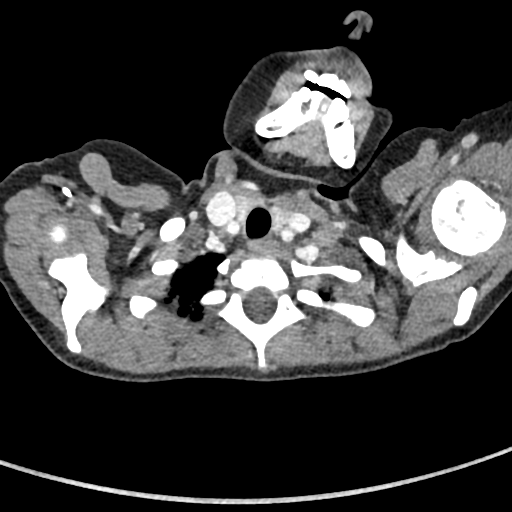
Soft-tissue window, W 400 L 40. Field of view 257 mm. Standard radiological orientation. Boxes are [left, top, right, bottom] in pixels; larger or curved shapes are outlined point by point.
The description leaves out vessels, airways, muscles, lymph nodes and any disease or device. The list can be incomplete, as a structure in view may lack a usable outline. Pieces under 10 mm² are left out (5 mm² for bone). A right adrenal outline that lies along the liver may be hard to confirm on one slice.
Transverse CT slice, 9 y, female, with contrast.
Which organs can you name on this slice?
Vertebral canal, right lung and esophagus.
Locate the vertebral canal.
Outline 259,286 267,288 272,293 276,304 276,311 274,315 263,323 253,321 246,314 244,310 243,301 244,297 251,289.
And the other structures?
- Right lung: outline 210,254 217,255 220,257 220,261 215,264 215,271 213,273 211,271 209,272 211,275 211,282 209,286 206,287 205,290 199,296 194,296 190,291 192,287 192,285 190,284 187,287 187,297 190,300 189,302 184,303 182,301 182,294 176,290 176,286 174,284 178,273 192,266 198,267 200,265 198,263 198,260
- Esophagus: outline 268,237 273,237 280,242 281,247 278,253 256,253 247,248 247,244 249,242 263,241
- Bone: outline 81,253 86,257 86,268 89,275 99,286 106,290 106,293 101,304 94,310 88,309 76,324 75,336 80,345 80,350 75,352 67,345 67,331 61,312 67,288 60,280 49,273 49,269 54,260 73,257; [51, 226, 65, 241]; outline 134,295 148,297 155,302 155,305 148,310 143,317 137,317 131,312 130,301; [152, 259, 177, 275]; outline 173,218 181,218 184,221 184,229 174,239 170,241 164,241 160,236 160,229 168,220; [201, 290, 225, 304]; [218, 259, 229, 274]; outline 234,293 238,294 241,298 242,309 245,316 255,324 264,324 271,319 277,309 279,297 284,294 290,298 294,306 304,316 279,330 266,342 263,349 265,364 263,366 259,365 257,348 254,343 219,314; outline 265,258 274,260 281,268 288,281 288,284 285,288 273,292 264,285 257,285 251,289 244,290 232,284 232,274 242,266 242,263 245,260; outline 302,87 320,92 331,101 339,98 349,108 348,119 353,126 355,151 354,162 350,167 344,168 338,165 329,154 325,130 318,118 304,122 284,136 265,137 256,131 255,127 259,119 277,109 293,92; outline 292,260 303,265 315,267 333,265 343,266 345,268 358,271 360,274 360,278 355,282 351,282 342,279 332,273 319,273 315,275 309,274 295,276 291,267; outline 299,290 310,290 314,292 320,298 321,302 325,305 332,306 336,303 347,303 369,308 374,314 373,319 368,325 360,326 347,316 330,307 326,307 323,305 315,306 301,301 297,297 297,293; outline 306,70 311,70 318,76 324,73 335,74 339,79 343,80 346,83 351,92 350,96 346,97 327,86 319,85 306,79 304,77 304,72; outline 362,237 371,238 378,241 381,244 384,250 385,260 385,263 383,265 379,264 372,259 363,249 359,242 360,238; outline 401,238 420,255 431,251 436,259 439,258 446,262 455,262 461,267 444,278 430,280 415,286 412,281 402,273 397,262 396,252 398,241; outline 457,180 472,183 498,204 499,210 505,214 505,224 498,239 485,251 474,255 464,255 446,247 438,239 432,226 431,212 437,195; outline 469,287 474,288 476,291 476,298 471,308 469,317 462,324 455,324 453,320 457,313 459,298 462,292
- Body surface (skin): outline 341,44 349,44 355,50 368,72 374,97 400,129 451,126 510,101 510,298 475,332 457,343 390,367 348,376 283,381 189,378 127,382 78,371 53,355 1,290 1,177 28,162 95,140 127,144 182,176 193,176 221,146 228,104 242,79 257,62 281,51; [352, 17, 365, 32]